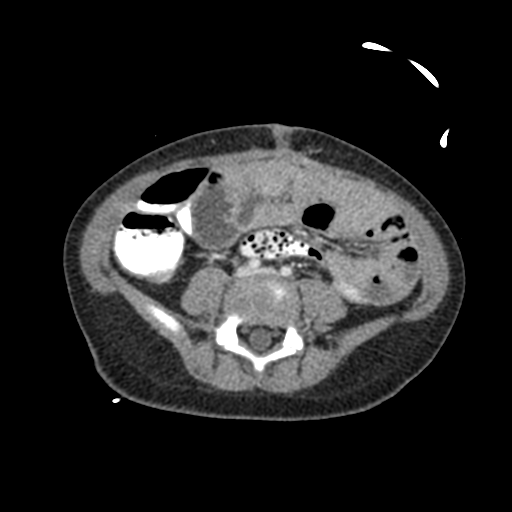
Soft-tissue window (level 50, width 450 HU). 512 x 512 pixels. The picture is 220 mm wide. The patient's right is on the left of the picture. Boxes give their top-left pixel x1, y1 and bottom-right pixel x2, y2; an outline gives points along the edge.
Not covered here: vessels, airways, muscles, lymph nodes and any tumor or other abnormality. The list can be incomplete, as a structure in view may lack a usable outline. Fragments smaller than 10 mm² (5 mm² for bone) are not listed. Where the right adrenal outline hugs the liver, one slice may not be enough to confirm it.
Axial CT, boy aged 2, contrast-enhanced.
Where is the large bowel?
Outline [196, 164, 209, 164, 210, 168, 189, 201, 173, 213, 185, 235, 181, 258, 173, 275, 166, 283, 152, 284, 126, 274, 117, 266, 112, 254, 114, 228, 122, 210, 148, 182, 163, 172]; x1=237 y1=227 x2=326 y2=266; area 16.8 cm².
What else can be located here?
- Small bowel: outline [274, 157, 286, 157, 305, 168, 362, 180, 400, 209, 415, 231, 422, 256, 420, 278, 405, 298, 391, 305, 367, 306, 344, 299, 331, 286, 333, 279, 328, 270, 326, 250, 377, 258, 376, 241, 335, 240, 300, 226, 275, 225, 248, 229, 229, 247, 209, 250, 197, 245, 187, 235, 174, 214, 192, 200, 215, 163]; area 35.3 cm²
- Bone: x1=149 y1=306 x2=178 y2=330; outline [232, 315, 236, 315, 241, 319, 235, 328, 238, 344, 256, 357, 265, 357, 281, 349, 283, 347, 286, 332, 290, 326, 295, 329, 301, 338, 302, 347, 292, 354, 266, 362, 263, 368, 258, 370, 255, 368, 254, 363, 250, 358, 226, 349, 216, 341, 216, 330, 229, 316]; x1=274 y1=288 x2=283 y2=297
- Body surface (skin): outline [264, 123, 318, 130, 361, 148, 408, 180, 437, 210, 457, 243, 464, 269, 461, 305, 445, 341, 427, 366, 393, 396, 372, 408, 344, 416, 301, 421, 213, 418, 157, 409, 122, 397, 98, 373, 69, 298, 63, 251, 75, 214, 108, 178, 161, 146, 207, 130]